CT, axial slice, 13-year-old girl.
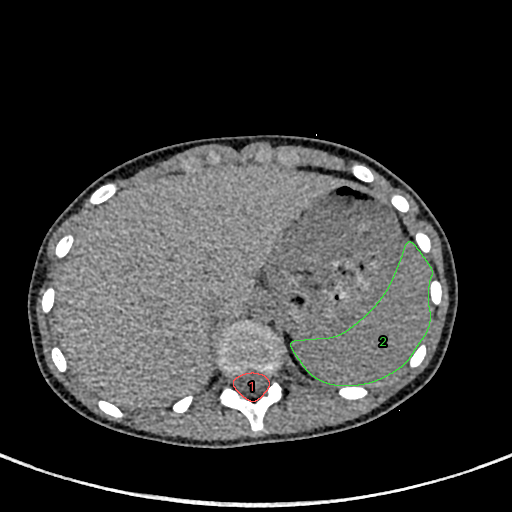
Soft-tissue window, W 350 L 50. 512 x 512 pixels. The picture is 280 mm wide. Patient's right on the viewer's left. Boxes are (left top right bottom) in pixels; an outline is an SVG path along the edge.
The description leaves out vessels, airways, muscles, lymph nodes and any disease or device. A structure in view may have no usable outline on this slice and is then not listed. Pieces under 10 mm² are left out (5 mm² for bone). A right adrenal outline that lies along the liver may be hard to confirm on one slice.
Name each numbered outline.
1: spinal canal
2: spleen
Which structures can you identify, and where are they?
| Organ or tissue | Where |
|---|---|
| Liver | outline M244 164L317 171L332 176L334 180L301 205L274 236L246 298L217 328L210 370L200 386L167 403L146 409L121 406L96 395L70 367L56 327L58 285L73 243L103 207L136 185L191 170Z |
| Spinal canal | outline M251 372L262 374L269 381V386L267 390L260 398L255 401H250L243 397L233 386V380L236 377Z |
| Stomach | outline M341 180L369 188L383 197L401 226L403 241L384 288L366 311L333 334L295 337L289 332L270 290L266 259L288 221L312 198Z |
| Spleen | outline M408 241L416 246L432 270L428 287L429 326L409 359L392 373L364 384L334 385L312 376L290 343L336 336L361 319L387 289Z |
| Bones | (42 289 54 311); (52 348 66 371); (56 236 73 257); (90 184 115 203); (99 401 121 417); (173 396 191 412); outline M274 383H276L280 387L281 395L278 400L267 407L261 422L262 428L258 430L252 429L250 421L240 410L223 404L220 397L224 390L230 389L233 390L241 399L255 404L263 397H266L268 395V389Z; (339 387 366 399); (354 166 373 181); (391 196 408 212); (410 345 425 366); (416 233 430 252); (430 281 441 303) |
| Skin surface | outline M248 135L302 136L353 148L385 166L421 198L447 238L457 279L455 318L441 363L417 392L390 411L362 425L309 439L207 449L142 439L89 420L51 389L40 371L32 346L28 291L46 233L86 187L127 160L181 142Z |